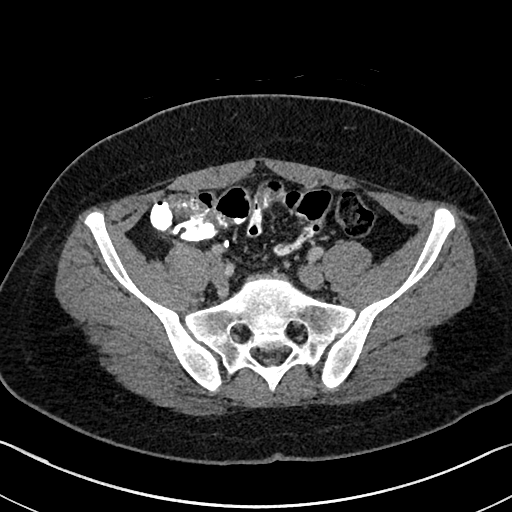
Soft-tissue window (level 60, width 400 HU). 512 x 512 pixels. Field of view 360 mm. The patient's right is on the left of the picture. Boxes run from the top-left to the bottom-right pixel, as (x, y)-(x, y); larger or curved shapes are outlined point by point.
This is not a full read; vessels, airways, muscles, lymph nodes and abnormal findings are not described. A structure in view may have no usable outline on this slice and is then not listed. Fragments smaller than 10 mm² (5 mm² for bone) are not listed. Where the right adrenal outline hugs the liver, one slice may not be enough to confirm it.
CT, axial slice, male, 13 years old, with contrast.
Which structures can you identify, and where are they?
[{"structure": "small bowel", "location": ["outline (270, 178) (280, 180) (285, 191) (328, 188) (333, 192) (329, 211) (325, 216) (325, 228) (302, 247) (283, 257) (273, 252) (273, 246) (293, 241) (306, 221) (294, 216) (281, 201) (276, 201) (270, 210) (262, 214) (263, 234) (255, 238) (246, 235) (248, 219) (230, 233) (207, 220) (217, 199) (229, 187) (238, 185) (253, 193) (259, 184)"]},
{"structure": "large bowel", "location": ["outline (205, 191) (215, 192) (213, 205) (205, 217) (205, 221) (212, 222) (217, 229) (226, 234) (229, 244) (227, 248) (216, 236) (202, 241) (189, 241) (175, 236) (165, 237) (152, 226) (150, 212) (153, 205) (161, 198) (176, 193)", "(332, 190)-(376, 239)"]},
{"structure": "bone", "location": ["outline (93, 212) (98, 212) (103, 216) (107, 234) (133, 284) (146, 297) (175, 312) (188, 335) (214, 358) (220, 379) (220, 383) (215, 389) (210, 390) (203, 386) (184, 368) (160, 319) (111, 272) (92, 231) (85, 222)", "outline (260, 279) (282, 280) (305, 296) (355, 313) (347, 328) (334, 335) (316, 362) (290, 366) (273, 389) (248, 366) (229, 372) (222, 356) (197, 339) (186, 324) (188, 315) (217, 306) (236, 295) (248, 282) with a hole (290, 320) (303, 323) (308, 330) (308, 341) (301, 348) (283, 334) with a hole (236, 322) (250, 327) (254, 333) (252, 342) (240, 345) (226, 337) with a hole (276, 340) (292, 348) (290, 356) (280, 366) (265, 368) (250, 356) (252, 346)", "outline (441, 208) (452, 215) (454, 226) (448, 232) (434, 261) (416, 282) (376, 314) (352, 368) (337, 385) (328, 387) (322, 379) (322, 374) (332, 346) (350, 329) (364, 308) (390, 296) (403, 285) (424, 248) (432, 229) (435, 213)"]},
{"structure": "body surface (skin)", "location": ["outline (232, 94) (321, 96) (375, 108) (420, 130) (475, 179) (491, 202) (511, 243) (510, 395) (435, 433) (366, 455) (324, 461) (219, 466) (162, 459) (92, 439) (31, 409) (1, 385) (1, 278) (20, 250) (36, 211) (54, 181) (80, 154) (116, 132) (179, 104)"]}]